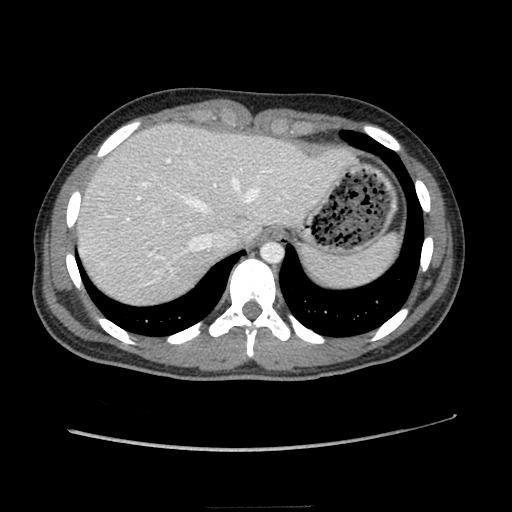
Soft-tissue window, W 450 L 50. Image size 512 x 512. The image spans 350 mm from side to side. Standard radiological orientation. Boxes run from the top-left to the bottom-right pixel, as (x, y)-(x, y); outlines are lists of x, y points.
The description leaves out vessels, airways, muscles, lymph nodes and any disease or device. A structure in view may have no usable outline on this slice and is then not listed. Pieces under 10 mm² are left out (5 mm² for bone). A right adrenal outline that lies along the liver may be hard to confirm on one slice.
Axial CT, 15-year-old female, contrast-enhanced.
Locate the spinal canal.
Outline (249, 301) (256, 302) (260, 308) (258, 315) (254, 318) (246, 317) (243, 312) (244, 305).
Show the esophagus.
Outline (270, 226) (278, 226) (284, 229) (285, 234) (283, 236) (271, 238) (262, 244) (257, 244) (255, 240) (257, 235) (261, 231).
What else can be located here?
- Liver: outline (165, 124) (275, 138) (295, 146) (308, 157) (327, 150) (345, 149) (358, 161) (338, 174) (298, 225) (271, 224) (263, 227) (252, 241) (218, 259) (192, 287) (175, 298) (156, 304) (128, 304) (99, 289) (82, 263) (77, 241) (80, 207) (92, 177) (114, 150) (132, 136)
- Right lung: outline (233, 254) (238, 254) (238, 257) (227, 274) (225, 286) (215, 304) (198, 321) (163, 335) (137, 333) (109, 319) (90, 296) (83, 279) (83, 273) (99, 293) (114, 302) (132, 308) (151, 308) (185, 296) (219, 262)
- Left lung: outline (344, 131) (364, 134) (397, 155) (411, 180) (421, 209) (423, 238) (417, 270) (401, 306) (372, 329) (349, 335) (327, 335) (319, 333) (311, 325) (306, 326) (286, 302) (280, 286) (280, 271) (287, 247) (294, 250) (303, 275) (314, 286) (328, 292) (356, 290) (381, 278) (398, 261) (408, 225) (408, 199) (396, 172) (378, 153) (349, 143) (342, 136)
- Stomach: outline (360, 163) (378, 168) (395, 191) (395, 211) (386, 230) (363, 249) (349, 254) (331, 253) (303, 240) (297, 233) (298, 226) (323, 199) (339, 175) (348, 167)
- Spleen: outline (390, 233) (398, 235) (396, 252) (390, 264) (374, 278) (354, 286) (329, 287) (318, 283) (307, 272) (300, 253) (300, 245) (305, 244) (327, 254) (349, 256) (366, 249)
- Bones: outline (75, 192) (78, 192) (80, 195) (79, 211) (74, 223) (71, 226) (68, 226) (66, 221) (67, 205) (72, 194); outline (68, 254) (72, 255) (75, 260) (80, 277) (79, 287) (77, 287) (73, 282) (67, 270) (66, 256); outline (135, 122) (139, 123) (137, 127) (123, 141) (106, 154) (102, 156) (98, 155) (100, 148) (111, 135) (120, 128); outline (100, 319) (108, 320) (122, 329) (133, 343) (127, 344) (108, 333) (100, 324); outline (198, 323) (199, 333) (195, 337) (180, 344) (174, 344) (168, 341) (168, 338) (170, 336) (178, 332) (181, 332); outline (248, 259) (262, 262) (273, 275) (275, 295) (271, 306) (289, 330) (289, 337) (285, 340) (275, 336) (267, 326) (257, 327) (254, 324) (262, 312) (261, 306) (254, 298) (250, 298) (242, 306) (242, 313) (251, 322) (250, 326) (245, 324) (232, 326) (218, 336) (213, 336) (209, 332) (210, 326) (232, 304) (229, 286) (234, 270); (246, 330)-(256, 356); outline (290, 316) (293, 317) (305, 328) (320, 336) (323, 339) (323, 341) (321, 343) (312, 343) (307, 342) (299, 337) (296, 334) (293, 327); outline (367, 126) (377, 128) (390, 135) (397, 142) (399, 148) (396, 150) (392, 149) (372, 137) (365, 130) (365, 127); outline (403, 309) (407, 310) (407, 313) (401, 323) (395, 329) (383, 337) (376, 340) (372, 340) (381, 326); outline (418, 180) (425, 186) (430, 197) (430, 208) (428, 211) (423, 209) (416, 192) (415, 185); outline (428, 237) (430, 237) (432, 240) (433, 250) (428, 266) (424, 270) (421, 265) (421, 254) (424, 241)
- Skin surface: outline (174, 88) (345, 96) (386, 111) (414, 133) (441, 166) (455, 197) (463, 227) (464, 260) (459, 286) (449, 310) (436, 329) (415, 348) (390, 361) (302, 381) (176, 379) (91, 361) (60, 344) (42, 323) (32, 291) (34, 228) (46, 193) (76, 145) (101, 120) (136, 98)